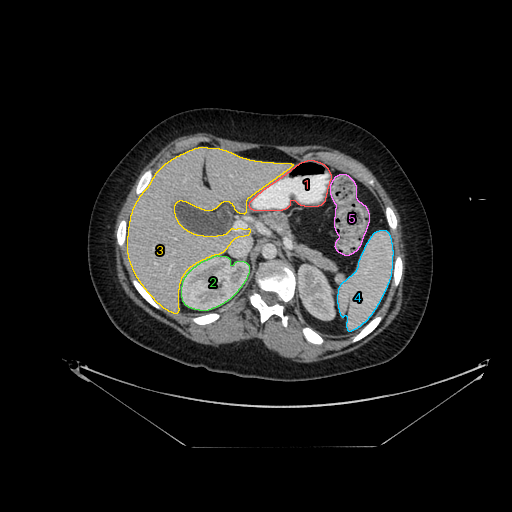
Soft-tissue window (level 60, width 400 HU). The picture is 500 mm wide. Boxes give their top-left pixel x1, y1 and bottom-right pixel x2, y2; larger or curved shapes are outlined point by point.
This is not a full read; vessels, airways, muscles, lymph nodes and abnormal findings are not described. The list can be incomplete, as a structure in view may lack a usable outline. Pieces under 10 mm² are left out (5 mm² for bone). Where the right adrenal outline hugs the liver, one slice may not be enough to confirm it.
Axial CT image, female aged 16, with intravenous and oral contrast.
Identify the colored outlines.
1: stomach
2: right kidney
3: liver
4: spleen
5: large intestine
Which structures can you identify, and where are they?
| Structure | Location |
|---|---|
| Spinal canal | x1=262 y1=291 x2=279 y2=305 |
| Liver | outline [198, 147, 219, 148, 255, 161, 293, 165, 249, 197, 244, 214, 237, 212, 228, 201, 212, 210, 181, 200, 175, 204, 178, 222, 194, 234, 216, 236, 231, 228, 249, 228, 250, 232, 235, 238, 223, 252, 197, 262, 185, 272, 178, 290, 179, 310, 173, 313, 157, 303, 136, 277, 127, 253, 128, 227, 132, 209, 155, 173, 171, 159]; 118.0 cm² |
| Gallbladder | x1=175 y1=202 x2=233 y2=234; 12.8 cm² |
| Spleen | outline [379, 230, 386, 230, 391, 238, 393, 250, 391, 276, 372, 314, 360, 326, 348, 331, 347, 317, 345, 315, 342, 317, 338, 308, 338, 288, 356, 270, 366, 243, 372, 234]; 32.0 cm² |
| Stomach | outline [307, 160, 314, 160, 324, 164, 331, 174, 325, 201, 321, 205, 304, 206, 291, 200, 290, 205, 282, 210, 253, 210, 249, 207, 249, 202, 258, 193, 296, 165]; 25.4 cm² |
| Pancreas | outline [265, 212, 283, 212, 287, 217, 290, 231, 294, 236, 296, 242, 298, 244, 301, 243, 308, 248, 320, 252, 324, 257, 335, 263, 337, 271, 325, 269, 299, 254, 294, 249, 292, 240, 289, 237, 280, 235, 260, 219, 259, 216]; 10.4 cm² |
| Large intestine | x1=330 y1=174 x2=369 y2=255; 21.3 cm² |
| Left adrenal gland | outline [282, 245, 291, 253, 297, 254, 305, 260, 294, 255, 291, 255, 289, 257, 290, 260, 285, 250, 281, 246] |
| Right kidney | outline [216, 255, 228, 257, 231, 265, 236, 261, 246, 262, 249, 265, 249, 273, 246, 280, 230, 299, 216, 307, 208, 310, 188, 307, 181, 297, 181, 286, 184, 277, 197, 264]; 25.9 cm² |
| Left kidney | x1=298 y1=263 x2=335 y2=320; 15.0 cm² |
| Bones | x1=117 y1=221 x2=125 y2=244; outline [134, 281, 136, 281, 145, 290, 158, 306, 157, 307, 152, 305, 142, 296, 134, 285]; outline [147, 172, 149, 172, 151, 175, 150, 180, 144, 189, 138, 193, 136, 191, 138, 183, 143, 175]; x1=194 y1=313 x2=218 y2=324; outline [254, 294, 258, 294, 260, 298, 268, 306, 276, 304, 281, 306, 282, 314, 285, 317, 287, 317, 286, 325, 282, 323, 282, 318, 275, 313, 272, 314, 265, 321, 261, 321, 259, 310, 251, 303, 250, 300]; outline [285, 268, 290, 270, 295, 278, 295, 287, 293, 295, 287, 301, 284, 301, 277, 292, 265, 290, 260, 285, 260, 280, 273, 278, 276, 276, 278, 276, 277, 279, 279, 281, 284, 276, 287, 275, 284, 269]; x1=303 y1=328 x2=322 y2=344; outline [377, 317, 380, 319, 377, 325, 369, 333, 360, 339, 354, 341, 354, 338, 372, 320]; x1=386 y1=208 x2=396 y2=228; x1=394 y1=258 x2=402 y2=284 |
| Skin surface | outline [196, 108, 331, 116, 365, 129, 393, 155, 421, 201, 433, 248, 433, 271, 425, 311, 409, 342, 393, 358, 358, 371, 311, 381, 269, 381, 185, 365, 133, 342, 112, 323, 96, 294, 88, 267, 88, 226, 94, 203, 113, 169, 148, 131, 170, 116] |